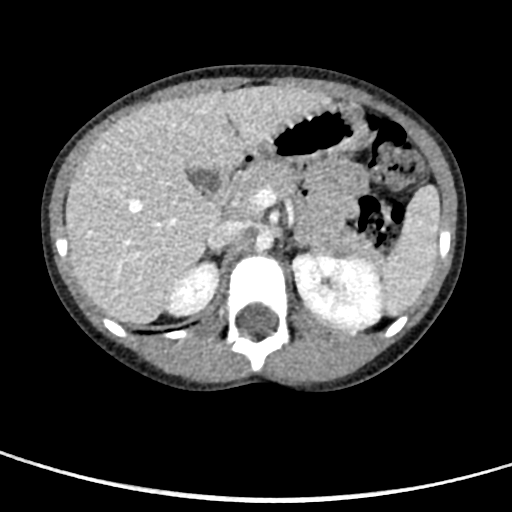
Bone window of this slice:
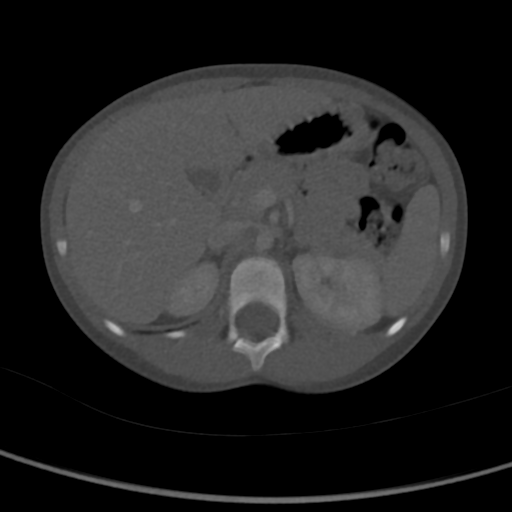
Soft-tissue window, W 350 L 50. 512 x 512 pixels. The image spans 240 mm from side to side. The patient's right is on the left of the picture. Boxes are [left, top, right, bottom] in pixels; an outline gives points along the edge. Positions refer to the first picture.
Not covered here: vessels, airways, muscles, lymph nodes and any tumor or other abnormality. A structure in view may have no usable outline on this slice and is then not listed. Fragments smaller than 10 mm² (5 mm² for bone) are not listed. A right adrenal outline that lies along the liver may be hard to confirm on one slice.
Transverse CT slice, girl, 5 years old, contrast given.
Anatomy:
Liver at outline 264,85 304,87 333,99 279,125 259,145 244,150 238,164 228,172 204,164 182,165 181,174 191,190 219,210 199,256 172,278 164,306 151,320 128,321 105,311 80,284 70,258 66,201 73,176 86,152 115,121 141,108. Right kidney: [167, 260, 218, 317]. The gallbladder is at [183, 167, 222, 197]. Pancreas at outline 266,161 279,162 289,167 295,176 295,192 362,237 383,256 383,267 381,269 365,254 331,255 311,251 308,246 300,245 295,238 296,216 293,203 287,194 272,187 262,187 254,193 251,204 261,213 256,219 247,220 234,214 223,200 227,184 239,172. Vertebral canal at [239, 304, 276, 335]. Duodenum at [242, 151, 261, 165]. Stomach: outline 337,103 351,103 360,110 365,129 365,139 360,145 312,159 292,160 267,158 262,155 261,147 278,129 310,112. Left kidney at outline 306,253 342,259 370,259 377,267 381,281 383,307 380,318 363,329 349,330 335,327 315,316 300,297 292,267 292,259. The small bowel is at outline 336,154 348,155 354,159 365,172 368,181 368,187 353,197 355,213 348,221 340,220 329,214 296,188 298,181 296,164 317,161. Large bowel at outline 367,110 396,119 415,144 428,171 427,178 409,192 404,202 399,233 387,252 376,248 353,227 359,211 356,199 370,189 370,173 364,164 370,146 364,117. The spleen is at outline 427,184 436,188 439,197 439,235 435,263 427,282 411,303 399,314 387,315 384,267 402,233 411,199. Bone at [56, 239, 67, 255]; [104, 319, 125, 336]; [166, 331, 185, 338]; outline 258,256 275,261 281,270 286,301 284,319 287,340 270,352 261,366 255,370 252,368 250,359 244,353 234,351 232,347 235,343 228,341 230,331 228,299 230,277 236,266 242,260 with a hole 256,300 269,305 280,318 278,330 258,343 239,337 233,324 236,312 247,303; [386, 317, 406, 336]; [440, 232, 449, 256]. Body surface (skin) at outline 227,64 313,66 375,84 424,117 444,139 457,162 465,190 467,224 463,260 455,286 420,339 396,362 365,381 327,392 302,392 270,385 191,391 164,385 127,367 97,345 68,313 53,286 42,246 41,204 48,173 63,146 98,112 133,90 179,72.